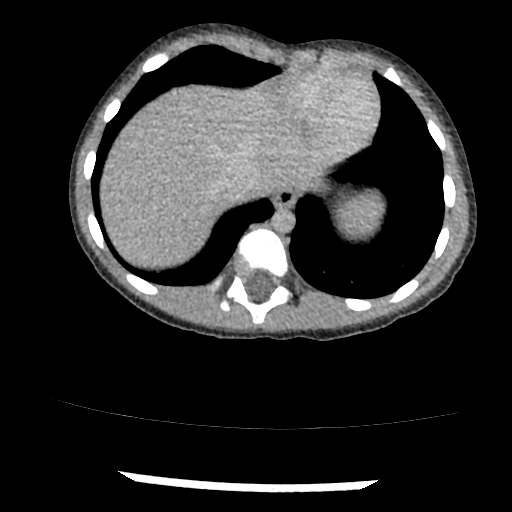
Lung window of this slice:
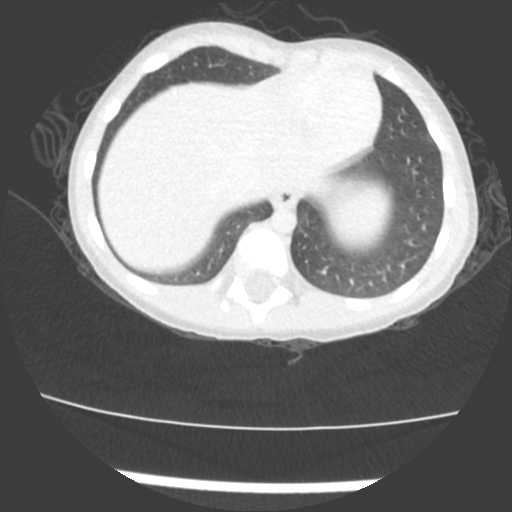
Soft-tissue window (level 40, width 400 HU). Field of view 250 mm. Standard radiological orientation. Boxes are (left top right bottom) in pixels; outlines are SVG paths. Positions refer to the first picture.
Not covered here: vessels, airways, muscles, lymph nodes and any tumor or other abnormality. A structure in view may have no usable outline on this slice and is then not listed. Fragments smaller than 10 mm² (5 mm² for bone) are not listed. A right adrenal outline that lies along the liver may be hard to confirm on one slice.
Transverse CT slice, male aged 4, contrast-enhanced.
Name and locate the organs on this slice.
Spinal canal: (245 272 273 301). Right lung at outline M197 46H220L247 58L248 84L223 85L191 81L172 85L140 105L119 128L105 154L97 182L96 200L93 175L96 155L106 125L119 112L122 103L145 74L161 68Z; outline M245 206L249 209V223L239 236L235 248L225 264L208 281L192 285H170L152 281L137 272L165 274L182 270L202 253L220 220L229 212Z. Left lung at (262 64 278 77); outline M375 73L399 87L410 98L439 149L443 169V218L427 260L410 279L384 295L346 297L323 291L309 283L294 266L290 242L296 226L297 204L306 197L321 204L334 235L345 246L366 247L382 233L390 210L386 191L376 183L345 179L339 175L372 146L380 125L382 99L374 80Z. The heart is at outline M336 66L356 67L369 76L377 91L378 112L373 138L366 146L345 159L326 162L310 150L289 123L283 106V89L287 76L294 70Z. The esophagus is at (274 188 294 208). The liver is at outline M277 76L283 78L280 99L287 124L309 152L327 165L315 186L300 191L280 186L268 193L230 204L212 223L200 246L177 263L154 267L139 265L123 257L106 229L102 184L110 153L132 119L155 100L181 88L244 91Z. Spleen at (336 189 384 240). Bones at (83 151 95 178); (88 214 103 247); (103 99 119 121); (126 274 157 294); (143 54 167 71); (212 279 221 289); (221 302 229 310); outline M236 277L241 280L247 295V300L250 303L260 305L267 302L275 289L279 286L287 290L288 294L286 300L283 303L278 304L269 309L266 312L262 322L255 323L253 321L250 311L244 305L236 301L232 296H228V291Z; (240 229 286 275); (346 299 370 310); (384 68 400 84); (390 280 418 302); (428 120 445 149); (435 228 449 257); (443 175 456 206). The skin surface is at outline M200 24L240 26L285 42L345 39L371 44L404 61L427 83L459 136L476 205V229L471 248L451 283L437 298L383 327L348 337L326 340L235 339L209 336L164 323L131 303L99 274L80 245L72 222L70 170L77 142L101 98L142 51L170 32Z.